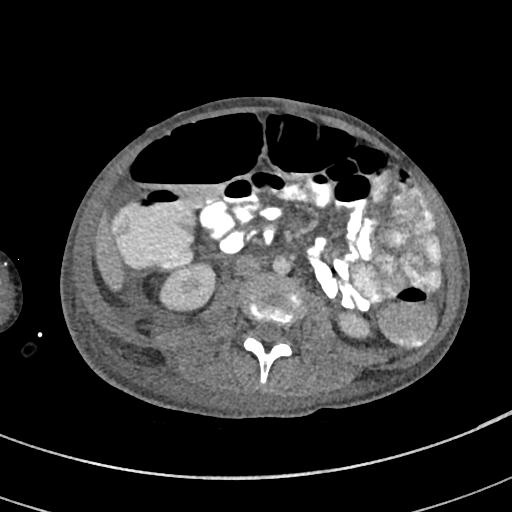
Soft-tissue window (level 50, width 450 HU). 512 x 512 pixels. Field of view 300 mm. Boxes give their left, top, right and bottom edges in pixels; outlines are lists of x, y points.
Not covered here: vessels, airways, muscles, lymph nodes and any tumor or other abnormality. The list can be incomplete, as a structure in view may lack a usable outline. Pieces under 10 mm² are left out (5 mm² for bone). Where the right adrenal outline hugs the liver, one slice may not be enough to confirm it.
Axial CT, 10-year-old girl, with contrast.
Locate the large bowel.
Outline (236, 111) (250, 111) (260, 119) (263, 126) (261, 155) (248, 173) (226, 182) (218, 198) (197, 209) (191, 245) (194, 258) (168, 273) (130, 268) (120, 255) (112, 217) (138, 191) (127, 173) (134, 156) (149, 141) (172, 128); outline (269, 112) (299, 114) (341, 128) (354, 135) (358, 142) (347, 157) (320, 172) (283, 171) (267, 157) (265, 120); outline (409, 286) (419, 288) (427, 293) (436, 311) (436, 324) (433, 332) (425, 343) (414, 348) (400, 347) (389, 341) (382, 333) (376, 317) (377, 307) (380, 302) (395, 297) (402, 289).
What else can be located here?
- Liver: outline (105, 213) (107, 213) (109, 218) (113, 241) (123, 268) (124, 281) (118, 290) (113, 289) (106, 284) (96, 258) (95, 244) (98, 225) (102, 215)
- Right kidney: left=159, top=262, right=215, bottom=311
- Small bowel: outline (361, 142) (380, 148) (403, 164) (415, 177) (429, 202) (439, 233) (443, 266) (441, 284) (436, 293) (408, 285) (381, 299) (368, 311) (335, 304) (312, 275) (306, 260) (306, 247) (321, 219) (320, 212) (308, 204) (292, 202) (287, 206) (284, 215) (277, 220) (279, 229) (271, 246) (264, 243) (259, 233) (239, 252) (227, 254) (202, 229) (199, 210) (219, 200) (228, 183) (264, 165) (286, 174) (318, 174) (348, 158)
- Left kidney: left=336, top=310, right=369, bottom=340
- Bone: outline (249, 337) (258, 341) (266, 354) (268, 354) (275, 345) (280, 343) (287, 344) (291, 350) (291, 353) (288, 356) (281, 355) (271, 363) (267, 371) (265, 381) (263, 383) (260, 380) (261, 368) (258, 357) (252, 351) (244, 347) (244, 342); outline (253, 304) (260, 313) (267, 311) (269, 314) (272, 314) (275, 310) (279, 310) (283, 314) (291, 315) (291, 317) (289, 321) (286, 322) (277, 321) (265, 316) (258, 318) (252, 313) (250, 308); left=290, top=294, right=299, bottom=305
- Body surface (skin): left=1, top=253, right=22, bottom=330; outline (256, 96) (324, 106) (365, 122) (399, 148) (431, 181) (459, 228) (469, 266) (467, 306) (459, 329) (432, 369) (386, 397) (364, 405) (324, 409) (297, 418) (228, 420) (175, 411) (147, 403) (105, 381) (81, 356) (68, 331) (60, 297) (62, 259) (76, 211) (98, 174) (129, 144) (178, 114) (220, 100)